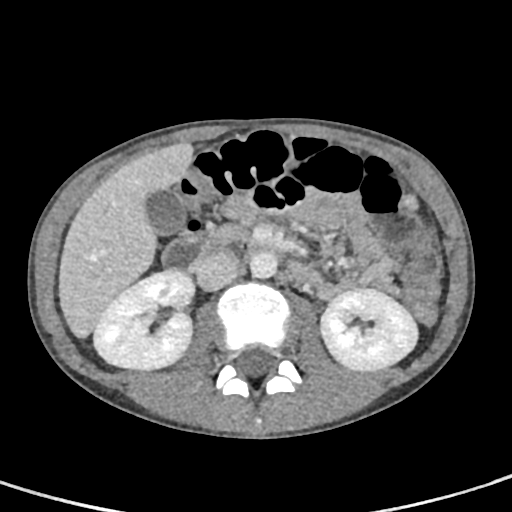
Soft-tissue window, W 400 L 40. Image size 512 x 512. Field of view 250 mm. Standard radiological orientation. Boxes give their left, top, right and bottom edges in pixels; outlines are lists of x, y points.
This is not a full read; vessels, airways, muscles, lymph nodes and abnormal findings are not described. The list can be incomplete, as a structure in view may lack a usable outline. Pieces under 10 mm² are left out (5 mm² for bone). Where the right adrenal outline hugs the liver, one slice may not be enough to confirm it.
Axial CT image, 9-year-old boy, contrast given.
Structures:
[{"structure": "liver", "location": ["outline (180, 143) (188, 143) (192, 147) (186, 168) (172, 184) (151, 189) (143, 199) (145, 219) (155, 239) (148, 265) (112, 298) (87, 335) (76, 335) (64, 313) (59, 291) (64, 245) (76, 214) (92, 193) (120, 168)"]},
{"structure": "right kidney", "location": ["outline (166, 270) (182, 270) (190, 276) (193, 282) (191, 299) (181, 309) (170, 304) (158, 304) (157, 309) (147, 309) (138, 318) (152, 334) (174, 314) (186, 314) (192, 325) (192, 337) (187, 348) (176, 361) (157, 369) (127, 368) (110, 363) (99, 354) (93, 342) (99, 320) (122, 292)"]},
{"structure": "gallbladder", "location": ["outline (164, 189) (170, 190) (181, 199) (186, 213) (186, 221) (183, 227) (177, 232) (167, 236) (158, 235) (153, 231) (145, 211) (146, 197) (155, 190)"]},
{"structure": "duodenum", "location": ["outline (175, 239) (192, 243) (205, 240) (243, 241) (249, 246) (249, 256) (247, 261) (244, 262) (237, 259) (226, 249) (216, 249) (202, 253) (186, 266) (165, 267) (160, 262) (160, 254) (163, 249)"]},
{"structure": "large bowel", "location": ["outline (261, 128) (314, 136) (329, 143) (278, 178) (218, 199) (204, 220) (203, 238) (193, 241) (181, 237) (180, 233) (188, 222) (188, 212) (182, 196) (174, 188) (188, 170) (194, 154) (213, 149) (232, 137) (243, 138) (252, 130)", "outline (368, 154) (377, 154) (391, 162) (402, 187) (403, 206) (427, 223) (435, 239) (442, 268) (439, 315) (435, 325) (420, 322) (406, 307) (403, 266) (369, 225) (362, 209) (359, 189) (365, 178) (364, 158)"]},
{"structure": "pancreas", "location": ["outline (223, 225) (241, 226) (250, 232) (249, 240) (246, 241) (238, 238) (216, 237) (216, 231)"]},
{"structure": "small bowel", "location": ["outline (332, 144) (361, 156) (363, 177) (356, 191) (359, 207) (367, 226) (401, 267) (399, 272) (388, 271) (382, 277) (400, 290) (400, 298) (377, 287) (357, 285) (342, 289) (328, 301) (322, 301) (310, 282) (296, 287) (278, 284) (274, 277) (279, 269) (279, 258) (286, 252) (302, 259) (330, 283) (342, 278) (357, 280) (362, 269) (355, 258) (352, 240) (335, 231) (316, 231) (298, 222) (258, 222) (249, 229) (218, 211) (227, 199) (275, 182)", "left=404, top=192, right=419, bottom=211"]},
{"structure": "left kidney", "location": ["outline (353, 288) (368, 288) (386, 294) (399, 303) (415, 322) (418, 334) (415, 345) (405, 356) (387, 367) (372, 371) (347, 367) (332, 355) (324, 341) (321, 332) (324, 311) (337, 295)"]},
{"structure": "bone", "location": ["outline (227, 365) (231, 366) (235, 370) (236, 373) (233, 377) (234, 378) (238, 378) (246, 383) (248, 390) (248, 394) (246, 396) (238, 393) (225, 394) (223, 393) (222, 386) (219, 388) (217, 387) (216, 383) (220, 372)", "outline (248, 284) (266, 286) (277, 291) (287, 304) (289, 313) (282, 324) (284, 335) (274, 347) (260, 341) (245, 343) (238, 349) (228, 346) (227, 332) (218, 313) (218, 304) (230, 288)", "outline (286, 360) (292, 364) (301, 381) (299, 383) (293, 381) (291, 383) (294, 388) (293, 391) (279, 391) (271, 394) (268, 393) (266, 390) (267, 383) (275, 376) (281, 375) (278, 372) (278, 368) (279, 365)"]},
{"structure": "body surface (skin)", "location": ["outline (283, 118) (339, 122) (379, 132) (414, 148) (442, 174) (463, 211) (471, 238) (475, 271) (469, 321) (448, 361) (418, 390) (377, 413) (325, 431) (274, 439) (220, 437) (167, 427) (114, 407) (78, 385) (46, 350) (34, 326) (28, 302) (30, 244) (36, 224) (53, 194) (71, 174) (94, 157) (153, 130) (201, 120) (268, 121)"]}]